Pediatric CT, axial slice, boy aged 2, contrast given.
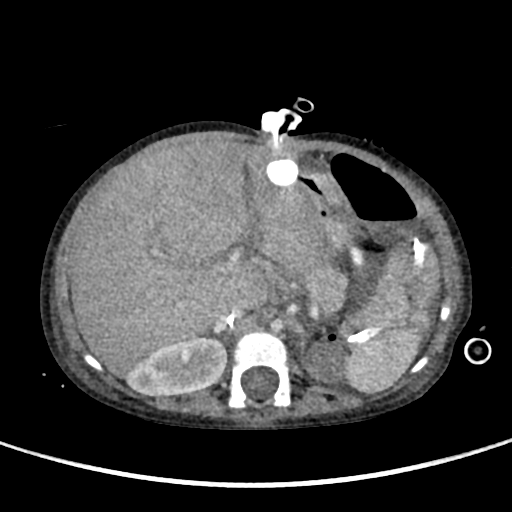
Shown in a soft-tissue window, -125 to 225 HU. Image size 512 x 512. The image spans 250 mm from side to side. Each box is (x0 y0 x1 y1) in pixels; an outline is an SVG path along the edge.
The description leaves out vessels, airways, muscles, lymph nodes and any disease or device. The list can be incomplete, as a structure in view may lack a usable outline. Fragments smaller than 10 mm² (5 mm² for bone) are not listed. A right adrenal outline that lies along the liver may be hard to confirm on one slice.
Structures:
[{"structure": "liver", "location": ["outline M202 141L272 146L288 152V156L274 157L269 161L264 166L265 175L276 186L297 184L300 187L331 245L332 257L295 279L261 250L257 242L259 236L254 232L222 253L216 266L260 283L266 291L265 300L257 306L222 315L200 335L149 351L124 375L118 376L91 351L78 326L70 288L76 236L93 200L114 176L163 148Z"], "area": "90.7 cm²"},
{"structure": "right kidney", "location": ["outline M198 338H213L219 341L227 353L222 373L211 384L194 391L154 396L140 393L127 383L126 376L131 368L146 355L170 344Z"], "area": "10.3 cm²"},
{"structure": "spinal canal", "location": ["outline M254 367L269 368L273 370L278 376L277 388L272 395L267 399H252L244 392L242 388L240 380L241 376L246 371Z"]},
{"structure": "stomach", "location": ["outline M306 173L324 174L335 186L343 206L334 208L331 212L336 216L350 220L355 229V239L352 244L345 249L338 250L334 246L312 202L300 185L298 176Z"], "area": "5.1 cm²"},
{"structure": "large intestine", "location": ["outline M328 332H337L341 336L345 349L343 380L339 384L327 383L311 377L304 369L302 363V359L311 345L322 335Z", "outline M337 152H349L368 160L391 173L405 186L421 213V223L413 238L399 243L379 244L370 237L353 217L327 170L329 159Z"], "area": "16.9 cm²"},
{"structure": "pancreas", "location": ["outline M323 267L339 271L347 280V286L341 306L337 311L331 314H328L323 310L309 293L305 285L306 279L314 271Z"], "area": "3.4 cm²"},
{"structure": "small intestine", "location": ["outline M423 235L431 242L440 273L439 304L430 331L424 335L414 325L395 326L348 351L340 324L372 296L386 263L388 248Z", "(348 244 366 270)"], "area": "16.0 cm²"},
{"structure": "spleen", "location": ["outline M397 328H413L420 334L419 348L413 361L386 388L370 393L360 391L348 379V358L367 341Z"], "area": "7.9 cm²"},
{"structure": "bones", "location": ["(86 356 99 368)", "outline M252 333L268 334L276 338L283 346L285 353L283 364L287 369L288 379L289 403L287 405L275 404L274 395L279 386V375L271 366L264 364L252 365L241 373L239 382L245 395L243 406L234 407L229 404L232 397L233 370L239 363L236 359L238 344L245 336Z", "(412 358 425 371)"]},
{"structure": "skin surface", "location": ["outline M200 120L235 122L286 137L315 130L360 138L400 158L442 198L457 223L467 251L471 271V310L445 370L418 399L372 419L339 425L297 429H200L155 423L111 409L93 399L66 376L48 346L40 318L42 265L60 213L78 187L97 168L133 142L170 126Z"]}]